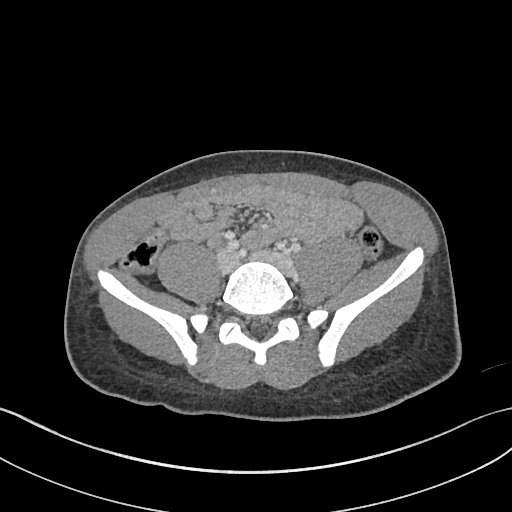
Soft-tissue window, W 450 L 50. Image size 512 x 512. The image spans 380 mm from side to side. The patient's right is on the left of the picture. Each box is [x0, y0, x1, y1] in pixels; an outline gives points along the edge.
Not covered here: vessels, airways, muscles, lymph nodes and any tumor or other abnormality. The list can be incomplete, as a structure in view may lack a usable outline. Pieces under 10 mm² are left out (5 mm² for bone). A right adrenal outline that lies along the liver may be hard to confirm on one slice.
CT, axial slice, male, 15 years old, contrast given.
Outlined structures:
- Small bowel: outline 257,183 348,200 364,211 364,219 351,235 331,236 310,244 289,235 251,251 240,245 239,238 251,229 270,228 273,224 272,213 254,205 236,205 232,225 199,242 172,241 167,229 155,221 183,201 226,194; area 44.6 cm²
- Large bowel: outline 156,226 159,226 165,230 167,233 167,239 155,261 153,272 150,274 132,274 121,270 118,265 120,257 131,246; [358, 224, 384, 261]; area 12.0 cm²
- Bone: outline 100,270 111,274 141,300 181,316 185,320 189,337 196,345 195,363 190,364 188,362 175,340 159,322 110,293 100,283 98,278 98,272; [190, 314, 207, 332]; outline 286,318 292,318 295,321 297,324 298,336 293,340 285,339 268,347 265,351 265,362 263,364 259,364 254,360 256,353 253,350 235,342 225,344 219,338 219,329 222,324 231,322 237,324 240,327 240,331 248,338 258,343 262,343 277,333 278,324 281,320; outline 249,262 268,263 283,276 292,296 278,309 270,313 251,314 242,312 224,301 223,295 230,276 240,266; [308, 309, 327, 328]; outline 418,247 421,248 423,252 421,264 413,273 374,300 355,316 348,324 338,342 333,362 325,366 320,359 318,345 329,329 336,311 367,295 380,286 398,268 407,255
- Body surface (skin): outline 236,150 296,150 344,158 400,180 431,205 447,244 461,342 459,363 451,375 381,411 355,417 292,421 179,413 159,405 145,405 108,395 77,375 66,352 64,315 72,263 87,227 115,200 161,172 195,158